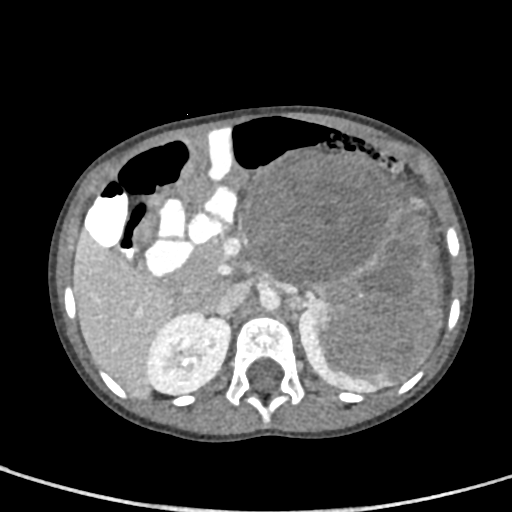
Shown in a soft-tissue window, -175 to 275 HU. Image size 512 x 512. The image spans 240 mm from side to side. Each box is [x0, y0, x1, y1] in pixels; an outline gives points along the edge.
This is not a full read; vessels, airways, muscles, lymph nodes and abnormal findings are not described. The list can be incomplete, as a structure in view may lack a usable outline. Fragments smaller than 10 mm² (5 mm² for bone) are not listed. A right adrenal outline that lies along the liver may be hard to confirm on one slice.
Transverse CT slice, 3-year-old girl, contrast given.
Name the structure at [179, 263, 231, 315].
Duodenum.
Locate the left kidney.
Outline 302,151 351,154 373,161 391,179 405,201 427,217 437,237 443,270 439,337 427,360 414,374 375,393 338,389 319,377 304,353 298,332 301,315 317,300 318,294 271,276 252,261 240,238 238,209 252,179 281,158.
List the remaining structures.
Spinal canal: [246, 358, 282, 391]
Liver: outline 83,228 118,258 162,282 173,297 173,312 155,331 145,352 143,375 151,389 148,400 132,398 102,369 84,337 74,293 74,264
Pancreas: [188, 235, 223, 270]; [409, 194, 432, 216]
Small intestine: outline 227,127 230,129 234,162 243,171 256,173 239,199 235,233 228,237 213,233 196,244 177,272 176,302 173,291 163,281 136,267 141,253 136,230 149,211 151,197 177,184 190,163 192,149 186,138
Large intestine: outline 173,139 183,140 188,145 189,160 175,183 158,189 148,198 146,212 134,230 138,255 134,261 128,262 92,236 85,226 86,214 103,186 126,159; outline 274,114 331,126 373,142 400,157 409,167 410,179 402,181 364,155 317,149 297,149 259,170 243,169 233,156 232,127 249,118
Right kidney: outline 185,313 226,319 230,329 229,345 219,370 208,383 188,394 171,395 158,391 150,384 145,372 146,359 150,344 161,327 172,318
Skeleton: [64, 288, 75, 317]; [101, 372, 125, 397]; [173, 395, 194, 405]; outline 256,318 270,318 278,321 285,326 291,337 297,377 303,391 303,396 297,403 292,403 292,397 282,391 281,382 285,372 282,366 268,355 257,357 246,368 245,376 249,386 240,396 236,405 226,396 234,374 233,364 238,336 243,326; outline 280,396 287,398 272,411 268,412 268,421 265,421 259,410 248,401 249,398 254,397 259,401 264,408 267,409 270,406 271,402 275,398; [339, 392, 362, 402]; [399, 372, 422, 393]; [447, 228, 459, 255]; [448, 299, 459, 328]
Outer skin contour: outline 286,106 295,109 331,108 378,120 416,140 437,161 461,207 473,250 473,303 461,344 441,378 418,401 380,423 347,435 321,439 260,436 206,443 167,435 129,421 101,401 84,382 56,329 48,291 48,257 62,207 76,181 97,158 143,132 206,114